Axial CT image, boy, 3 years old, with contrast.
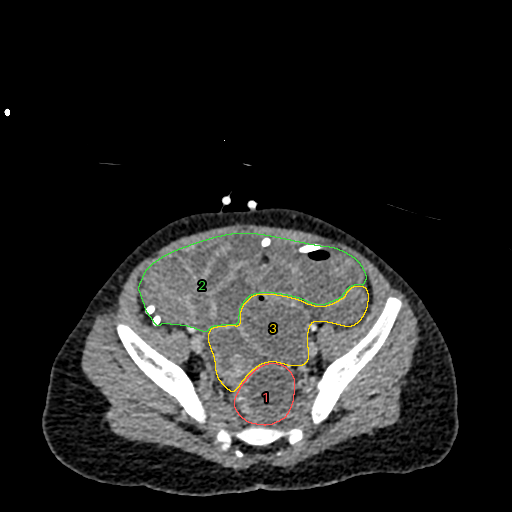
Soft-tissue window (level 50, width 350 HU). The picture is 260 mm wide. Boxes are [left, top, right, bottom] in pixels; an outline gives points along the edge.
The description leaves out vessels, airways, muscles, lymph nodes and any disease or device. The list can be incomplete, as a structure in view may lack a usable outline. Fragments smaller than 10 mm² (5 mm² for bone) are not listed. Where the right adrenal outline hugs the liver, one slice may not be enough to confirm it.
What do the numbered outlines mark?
1: rectum
2: small intestine
3: large intestine
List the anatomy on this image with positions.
| Structure | Location |
|---|---|
| Small intestine | outline 231,233 257,233 337,248 360,263 366,279 362,285 350,286 341,297 325,304 280,293 255,293 241,305 236,324 215,325 207,331 179,324 156,325 146,312 138,290 145,270 174,250 |
| Large intestine | outline 353,286 363,286 367,290 368,301 363,316 351,326 312,322 307,333 308,359 304,364 262,363 234,391 227,389 218,379 208,333 213,327 238,325 241,308 251,296 276,294 325,306 342,298 |
| Rectum | outline 268,363 281,364 291,372 294,378 293,401 286,416 279,421 265,425 251,423 238,414 234,407 234,399 246,378 255,369 |
| Bones | outline 119,325 126,325 152,349 184,372 201,404 204,415 202,421 190,415 174,396 160,387 138,366 119,336 117,329; [218, 430, 229, 448]; [238, 428, 282, 444]; [289, 429, 301, 443]; outline 391,297 399,300 401,304 386,338 379,349 342,390 328,414 316,423 312,417 312,408 320,391 318,384 325,371 369,333 381,315 386,302 |
| Skin surface | outline 245,206 287,208 324,220 370,248 414,290 443,336 455,373 457,431 449,451 438,462 415,471 363,475 309,489 191,496 99,482 76,473 55,456 42,428 50,373 60,348 102,285 142,241 166,224 192,214 |